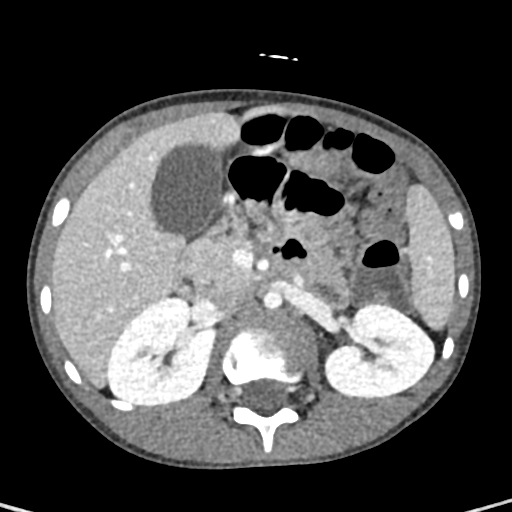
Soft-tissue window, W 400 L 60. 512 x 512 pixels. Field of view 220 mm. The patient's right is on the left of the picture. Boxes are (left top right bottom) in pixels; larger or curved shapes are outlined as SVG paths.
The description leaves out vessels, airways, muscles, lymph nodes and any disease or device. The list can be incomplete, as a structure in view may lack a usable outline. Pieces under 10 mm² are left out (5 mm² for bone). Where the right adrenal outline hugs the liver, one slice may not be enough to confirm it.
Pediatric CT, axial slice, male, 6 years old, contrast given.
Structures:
- Spinal canal: outline M261 379L272 380L279 383L284 388L286 393L285 401L279 408L265 413L255 411L250 408L246 405L243 399V393L245 388L250 383Z
- Liver: outline M263 106H278L289 111L268 110L245 117L238 125L236 139L229 145L186 139L169 146L158 158L147 188L148 216L160 233L182 238L184 246L175 262L171 291L141 310L121 330L107 357L104 385L97 387L65 349L54 316V257L75 202L96 175L140 136L190 116L222 113L237 117Z
- Gallbladder: outline M190 141L211 144L219 151L221 188L215 209L204 226L188 235L175 236L165 233L154 223L149 208V190L160 158L177 144Z
- Spleen: outline M414 184L424 186L433 197L444 218L453 249V296L445 323L438 330L424 321L413 302L406 197Z
- Stomach: outline M303 152H326L339 156L347 168V176L341 180H331L292 165L288 163L285 159L287 155Z
- Pancreas: outline M231 233H238L243 238L241 245L232 254L233 263L241 268L256 272L259 279L253 285L242 287L207 285L197 275L185 250L189 244L201 237Z
- Duodenum: outline M181 254L185 256L188 264L201 284V293L194 300L186 299L181 296L175 290L174 287V274Z; (218 209 234 223)
- Small intestine: outline M248 153L273 157L332 184L344 195L350 220L360 239L349 266L348 303L345 307H334L310 293L303 286L300 274H294L287 281L272 277L271 260L227 176L230 161L239 154Z
- Large intestine: outline M267 112L286 115L306 113L330 126L371 134L393 149L408 179L403 224L406 240L402 253L408 270L411 312L382 303L357 306L352 302V261L366 242L358 217L363 209L372 205L368 198L369 187L334 151L287 153L243 144L240 140L242 122Z
- Right kidney: outline M167 298H179L188 305L190 314L185 332L203 328L214 331L201 382L188 396L171 402L150 405L120 399L112 392L107 374L114 345L137 316Z
- Left kidney: outline M366 305H382L398 311L416 324L433 345V359L425 373L396 393L355 396L338 391L326 378L325 361L339 347L358 348L361 358L370 363L383 352L387 344L385 341L363 334L354 324L355 313Z
- Bones: (40 286 51 313); (52 198 69 225); (65 361 80 383); (112 400 132 410); outline M243 331H250L253 334L259 335L265 334L262 346L272 354L280 351L281 357L284 360V372L289 377L298 375V379L289 382L261 377L239 384L232 383L223 370V360L232 340Z; outline M237 407H245L262 417H270L283 408H289L297 414L298 418L293 422H284L276 427L272 437L271 449L267 452L264 449L263 439L260 431L254 425L239 423L234 419V409Z; (443 338 453 358); (448 212 463 229); (458 274 468 297)
- Skin surface: outline M220 88L284 91L322 97L384 118L419 138L440 158L469 205L479 243L481 283L475 326L463 363L450 386L429 410L396 435L370 449L332 461L303 465L228 471L164 467L126 451L96 430L58 388L40 355L28 313L27 262L40 210L59 172L98 129L123 111L161 96Z